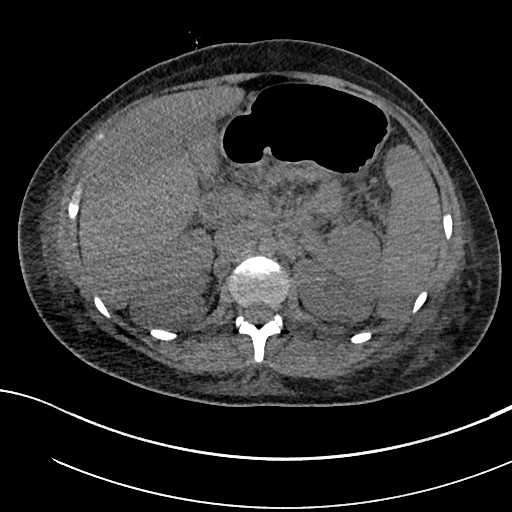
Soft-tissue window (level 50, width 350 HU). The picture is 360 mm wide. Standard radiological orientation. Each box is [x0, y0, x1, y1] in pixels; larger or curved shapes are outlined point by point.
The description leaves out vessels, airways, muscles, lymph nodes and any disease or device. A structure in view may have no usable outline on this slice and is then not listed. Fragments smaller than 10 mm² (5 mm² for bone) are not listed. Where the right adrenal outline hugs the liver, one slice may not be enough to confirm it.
Axial CT, 15 y, girl.
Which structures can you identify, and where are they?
Liver: outline 230,86 240,87 245,92 239,105 221,118 200,119 186,135 185,144 200,194 191,218 142,269 125,305 111,307 92,281 80,250 81,199 106,140 128,111 146,101 177,92; 91.7 cm²
Right kidney: outline 194,227 206,229 212,241 211,272 202,295 207,305 205,317 189,327 172,330 138,325 129,311 130,298 138,280 161,252; 30.4 cm²
Gallbladder: [188, 120, 219, 189]; 8.2 cm²
Duodenum: outline 222,182 227,182 229,186 218,195 216,201 218,209 222,216 221,224 214,229 198,224 194,220 194,214 200,201 201,192 211,191 219,183; 4.6 cm²
Pancreas: [218, 189, 267, 219]; 6.1 cm²
Stomach: outline 290,81 350,90 376,102 388,112 391,121 389,133 363,177 349,179 321,167 286,162 235,167 226,161 220,143 223,124 245,110 265,86; 60.8 cm²
Spinal canal: [244, 300, 272, 321]
Small intestine: outline 276,163 287,164 295,168 319,169 336,176 343,189 344,206 342,211 319,230 305,233 292,232 287,224 287,217 296,208 311,199 317,193 318,188 306,178 280,185 268,183 264,178 266,167 269,164; 14.7 cm²
Left kidney: outline 345,224 361,226 378,238 381,271 377,298 369,315 356,324 336,325 315,316 304,305 296,287 293,265 308,253 324,251 327,234; 33.4 cm²
Spleen: outline 397,143 413,148 424,162 439,199 440,227 435,264 429,279 407,309 385,320 377,311 392,204 392,189 385,175 385,154 389,146; 38.5 cm²
Bones: outline 78,184 80,184 81,186 81,191 77,203 77,211 75,215 71,217 69,212 69,204 75,187; [94, 298, 108, 316]; [98, 133, 104, 139]; [151, 330, 175, 339]; [226, 256, 286, 306]; outline 240,316 245,322 253,325 257,330 260,330 264,325 272,321 276,316 279,316 281,319 281,325 278,327 280,330 277,333 269,335 266,338 263,349 263,356 260,361 256,361 254,357 254,346 251,336 246,333 241,333 239,330 240,327 236,324 236,320; [352, 333, 370, 342]; [414, 292, 426, 311]; [443, 215, 451, 237]
Skin surface: outline 276,38 341,48 396,76 429,107 451,135 485,197 501,256 501,285 495,312 475,348 452,371 426,387 372,403 333,407 220,407 176,399 135,387 87,365 52,334 28,294 18,255 20,209 36,169 58,139 105,96 155,64 196,48